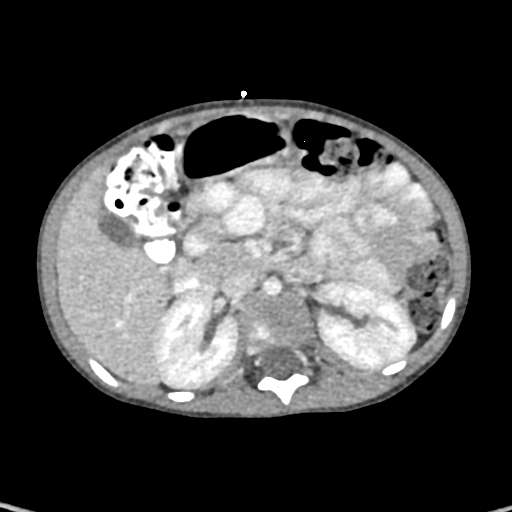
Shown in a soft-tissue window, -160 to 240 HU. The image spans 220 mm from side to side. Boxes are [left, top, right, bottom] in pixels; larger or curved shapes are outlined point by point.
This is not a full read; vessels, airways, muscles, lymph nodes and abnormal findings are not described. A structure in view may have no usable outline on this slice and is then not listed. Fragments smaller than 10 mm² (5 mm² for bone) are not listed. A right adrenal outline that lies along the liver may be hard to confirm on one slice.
CT, axial slice, 2 y, female, with contrast.
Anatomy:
Liver: outline 100,166 104,169 103,189 94,213 98,231 117,247 141,250 169,287 169,299 155,325 150,343 150,360 158,380 153,385 124,379 91,354 70,326 58,298 57,242 62,216 75,191. The gallbladder is at outline 102,209 107,210 124,220 136,233 139,238 140,245 138,247 127,247 119,245 109,239 100,230 97,224 97,213 99,210. The large intestine is at outline 180,123 187,124 187,129 179,148 177,173 187,183 189,192 184,201 183,234 166,277 147,257 134,226 105,205 106,161 141,136; outline 296,116 312,116 359,130 387,145 396,154 397,159 390,164 375,165 341,180 305,169 291,160 292,141 288,122; outline 434,225 440,225 445,229 453,271 446,287 439,321 433,332 426,336 418,330 410,311 396,295 396,292 404,285 407,268 439,249 437,236 430,230. Right kidney: outline 199,290 208,292 212,298 203,340 209,343 219,321 229,315 238,326 235,353 230,364 207,385 196,389 176,389 165,384 156,371 152,357 153,341 158,324 169,307 180,297. Duodenum at outline 180,256 190,256 196,258 199,268 205,276 220,280 221,284 219,290 216,293 212,293 206,288 201,287 186,291 179,295 175,295 172,289 171,276 174,263 176,259. Stomach: outline 238,112 263,114 283,124 289,139 288,155 255,163 209,181 191,182 185,179 180,173 180,160 183,142 190,128 212,118. Small intestine at outline 281,161 333,182 348,182 377,167 396,163 403,165 423,186 440,215 427,228 435,236 436,249 408,263 401,283 394,290 350,277 307,278 296,275 280,267 289,258 289,250 262,236 221,239 200,255 184,250 188,226 186,201 197,188 256,166. The pancreas is at outline 226,241 239,242 245,245 261,261 261,266 250,272 233,270 228,272 223,277 213,277 205,273 201,267 201,260 203,256 213,247. Spinal canal at outline 276,345 284,345 290,347 303,363 299,370 284,379 278,379 275,377 264,375 260,369 260,359 263,353 270,347. Left kidney at outline 332,280 354,281 395,297 409,314 415,330 415,341 410,350 385,367 366,370 351,365 329,348 318,333 320,308 332,310 360,327 366,321 365,317 356,317 316,291 320,284. The bones are at [90, 359, 117, 386]; [168, 391, 193, 401]; outline 294,374 304,375 308,380 304,384 298,386 293,391 289,401 286,404 272,390 262,390 258,387 258,384 265,377 272,377 274,379 284,381; [383, 360, 405, 375]; [441, 298, 454, 328]. Skin surface at outline 250,99 306,102 382,130 422,156 441,176 456,200 467,233 471,266 463,317 451,342 436,362 408,386 382,401 346,411 263,418 193,417 149,409 113,398 92,385 64,357 48,329 38,294 37,243 48,204 66,176 105,142 160,114 200,103.